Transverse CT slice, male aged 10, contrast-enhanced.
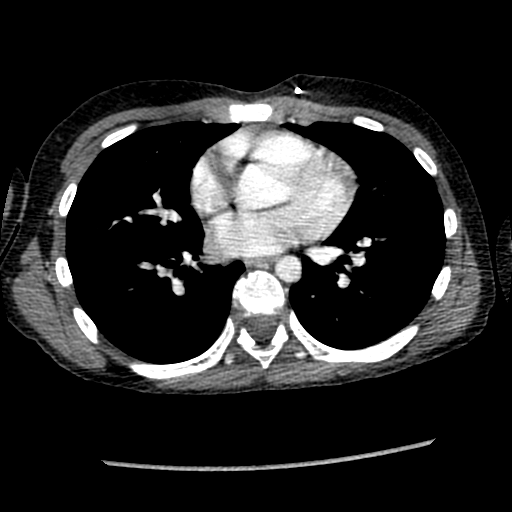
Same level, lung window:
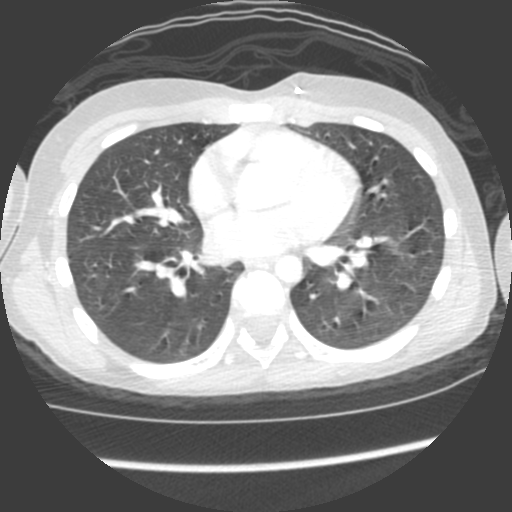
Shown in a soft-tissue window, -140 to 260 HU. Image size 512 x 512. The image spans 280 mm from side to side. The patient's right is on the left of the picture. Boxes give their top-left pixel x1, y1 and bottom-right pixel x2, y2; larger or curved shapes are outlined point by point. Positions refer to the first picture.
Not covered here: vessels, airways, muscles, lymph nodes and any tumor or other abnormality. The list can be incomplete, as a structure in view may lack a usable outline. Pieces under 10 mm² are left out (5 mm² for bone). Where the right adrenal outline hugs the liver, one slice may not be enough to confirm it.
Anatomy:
Right lung: outline [180, 122, 234, 124, 236, 127, 210, 144, 192, 166, 188, 203, 201, 224, 203, 237, 200, 251, 195, 255, 182, 250, 178, 264, 201, 272, 205, 265, 225, 267, 240, 262, 244, 269, 233, 282, 229, 311, 213, 342, 193, 357, 158, 363, 138, 358, 115, 345, 86, 312, 78, 298, 68, 262, 66, 225, 78, 186, 103, 151, 147, 128] with a hole [156, 190, 163, 203, 182, 216, 179, 223, 161, 226, 157, 216, 139, 213, 154, 206, 152, 193] with a hole [142, 261, 176, 267, 176, 273, 184, 280, 185, 294, 176, 296, 168, 279, 159, 278, 154, 271, 139, 268, 137, 265]
Heart: outline [250, 125, 278, 126, 334, 152, 355, 176, 354, 196, 341, 220, 321, 241, 265, 256, 213, 260, 206, 252, 206, 231, 192, 203, 192, 173, 199, 158, 215, 143, 232, 131]
Esophagus: x1=246 y1=258 x2=271 y2=268
Spinal canal: x1=247 y1=316 x2=275 y2=341
Left lung: outline [316, 122, 352, 124, 397, 140, 432, 179, 443, 211, 443, 259, 425, 303, 405, 325, 363, 347, 341, 349, 320, 341, 300, 322, 290, 301, 291, 288, 303, 276, 305, 258, 325, 267, 344, 256, 346, 260, 336, 273, 335, 283, 340, 289, 345, 289, 352, 281, 354, 269, 367, 263, 367, 250, 383, 239, 364, 235, 350, 250, 327, 242, 356, 201, 361, 184, 354, 168, 342, 156, 291, 127, 308, 127]
Bones: x1=55 y1=258 x2=71 y2=285; x1=59 y1=184 x2=75 y2=215; outline [76, 308, 84, 312, 95, 326, 96, 337, 93, 341, 85, 335, 78, 325, 74, 317, 74, 310]; x1=103 y1=126 x2=134 y2=146; outline [228, 319, 233, 325, 233, 334, 218, 360, 205, 369, 175, 377, 154, 378, 143, 375, 134, 368, 138, 365, 176, 364, 188, 361, 201, 355, 207, 351, 220, 337, 227, 326]; x1=230 y1=104 x2=272 y2=121; x1=233 y1=271 x2=284 y2=312; outline [281, 324, 284, 327, 287, 339, 281, 344, 277, 352, 265, 368, 254, 356, 237, 341, 240, 332, 243, 328, 254, 341, 252, 348, 254, 350, 270, 351, 275, 347, 272, 345, 271, 341, 278, 327]; outline [292, 312, 299, 324, 314, 339, 331, 348, 348, 352, 359, 352, 368, 349, 383, 343, 406, 329, 412, 327, 416, 329, 414, 335, 402, 347, 384, 359, 370, 362, 357, 360, 327, 362, 314, 357, 295, 335, 290, 327, 289, 321]; x1=355 y1=117 x2=382 y2=130; x1=415 y1=149 x2=436 y2=174; x1=433 y1=267 x2=450 y2=297; x1=444 y1=209 x2=457 y2=236
Skin surface: outline [300, 74, 372, 82, 414, 101, 435, 120, 458, 152, 488, 226, 495, 231, 510, 228, 510, 287, 497, 298, 483, 328, 473, 339, 453, 351, 406, 369, 340, 385, 178, 395, 146, 393, 78, 377, 61, 367, 15, 328, 1, 298, 1, 211, 15, 178, 29, 166, 46, 137, 67, 115, 90, 97, 130, 82, 179, 79, 239, 90, 259, 90]